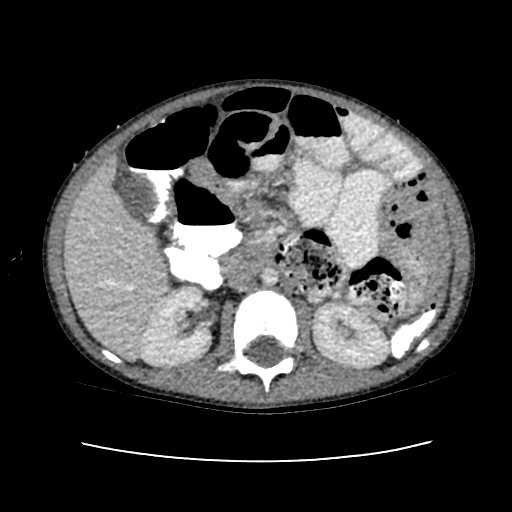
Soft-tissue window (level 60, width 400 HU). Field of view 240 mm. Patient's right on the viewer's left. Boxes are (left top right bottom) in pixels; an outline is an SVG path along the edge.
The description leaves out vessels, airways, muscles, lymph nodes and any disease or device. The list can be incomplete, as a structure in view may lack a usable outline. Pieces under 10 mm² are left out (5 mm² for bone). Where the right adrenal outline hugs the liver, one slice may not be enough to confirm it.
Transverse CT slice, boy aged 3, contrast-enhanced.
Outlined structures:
[{"structure": "spinal canal", "location": ["(248 335 283 367)"]},
{"structure": "liver", "location": ["outline M110 154H114L117 161L111 184L113 195L133 220L155 230L168 275L167 288L154 301L143 320L136 361L123 358L91 334L74 306L64 271L63 248L68 216L90 176Z"], "area": "28.4 cm²"},
{"structure": "gallbladder", "location": ["(118 175 154 217)"], "area": "2.6 cm²"},
{"structure": "duodenum", "location": ["(225 247 271 275)"], "area": "2.2 cm²"},
{"structure": "small intestine", "location": ["outline M254 84L278 85L317 94L367 116L402 140L435 175L447 209L452 249L451 276L447 284H443L405 319L409 306L408 281L402 266L389 256L377 251L358 265L350 266L344 261L331 234L310 224L282 234L274 248L244 244V229L234 207L216 190L188 175V164L209 150L221 118L220 98L230 91Z"], "area": "72.5 cm²"},
{"structure": "large intestine", "location": ["outline M202 101L215 104L219 117L205 153L192 158L184 172L192 181L215 192L232 208L242 232L239 244L224 259V285L214 291L197 283L172 280L160 233L154 224L144 220L156 205L152 184L142 175L126 172L120 157L121 148L131 135L174 110Z", "outline M304 227L326 231L349 268L360 267L375 254L398 265L407 288V307L402 321L445 288V303L439 317L424 338L404 357L396 360L392 355L391 336L383 326L348 301L328 298L311 304L303 296L281 287L274 262L276 246L282 237Z"], "area": "48.0 cm²"},
{"structure": "right kidney", "location": ["outline M185 285L195 286L202 292L205 304L199 311L191 313L187 317V322L193 326H208L212 336L209 349L203 356L183 365L166 368L148 365L140 354L142 332L148 316L162 297Z"], "area": "9.4 cm²"},
{"structure": "left kidney", "location": ["outline M335 300L345 302L357 309L384 332L389 343V354L383 362L363 369L350 368L332 361L318 351L312 336L313 313L318 306Z"], "area": "8.7 cm²"},
{"structure": "bones", "location": ["(103 350 120 362)", "outline M263 290L281 295L289 302L295 313L297 326V335L291 347L285 346L273 335L260 334L249 341L241 351L244 357L263 368H270L286 358L292 359L291 370L287 373H277L270 380L267 390L263 380L256 373L244 374L236 368L231 370L218 368L228 364L235 357L234 323L240 304L251 294Z", "(418 340 428 350)"]},
{"structure": "skin surface", "location": ["outline M252 77L318 84L346 93L347 97L390 116L433 152L463 198L471 222L475 251L473 283L467 307L456 331L443 348L395 385L338 401L272 409L222 407L175 399L136 389L102 371L75 347L54 313L42 265L44 230L54 198L76 162L112 131L162 102L221 80Z"]}]